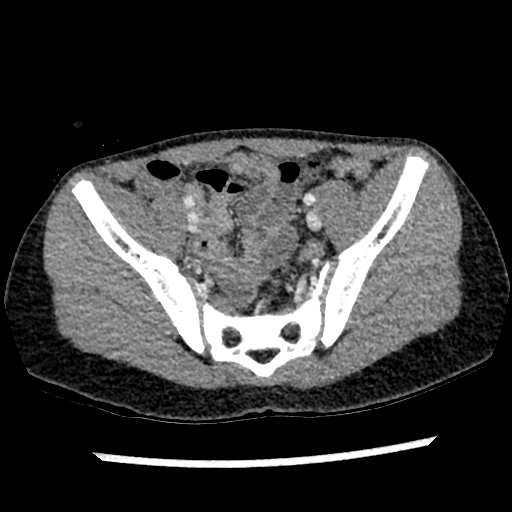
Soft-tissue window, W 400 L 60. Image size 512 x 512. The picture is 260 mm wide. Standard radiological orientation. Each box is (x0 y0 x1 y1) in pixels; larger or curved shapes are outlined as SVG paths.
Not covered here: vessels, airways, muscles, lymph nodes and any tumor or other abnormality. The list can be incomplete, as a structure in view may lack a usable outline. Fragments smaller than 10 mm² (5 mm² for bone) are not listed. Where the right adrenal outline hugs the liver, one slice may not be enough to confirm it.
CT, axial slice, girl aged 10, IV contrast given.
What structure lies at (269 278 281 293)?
Rectum.
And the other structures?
Small intestine: outline M237 150L280 161H321L318 176L303 189L293 208L291 222L298 231V242L291 260L292 269L267 279L253 302L243 307L229 303L222 296L216 280L190 255V241L200 229V215L194 199L176 192L149 197L141 194L135 186L139 172L151 160L166 159L178 163L212 161Z with a hole M261 171L267 173L265 180L251 187L236 205L242 230V249L235 258L227 249V235L233 227L227 204L243 188L232 182L229 174L243 173L256 178Z
Large intestine: (297 239 325 263); (326 155 371 180)
Bones: outline M82 180L91 183L110 213L133 240L146 250L169 259L184 277L196 302L204 346L201 352L193 349L178 332L142 275L120 257L97 232L72 191Z; outline M409 156H417L427 163L413 203L403 223L373 259L347 321L335 340L328 346L322 342V321L311 351L288 360L268 376L257 375L234 361L216 360L202 325L205 304L231 317L290 314L311 297L316 287L313 281L319 279L320 272L328 264L318 296L321 318H324L326 295L339 255L365 236L385 211Z with a hole M289 321L298 323L301 328V337L295 344L279 336V331Z with a hole M228 325L242 336V341L234 348H226L221 342V330Z with a hole M263 347H277L280 351L266 364H259L245 354L250 348Z
Skin surface: outline M249 127L302 128L410 138L429 145L448 161L482 208L510 269V300L495 343L477 368L413 397L352 413H260L208 423L148 419L46 383L29 370L12 331L3 301V289L27 226L59 180L72 168L101 156L190 133Z